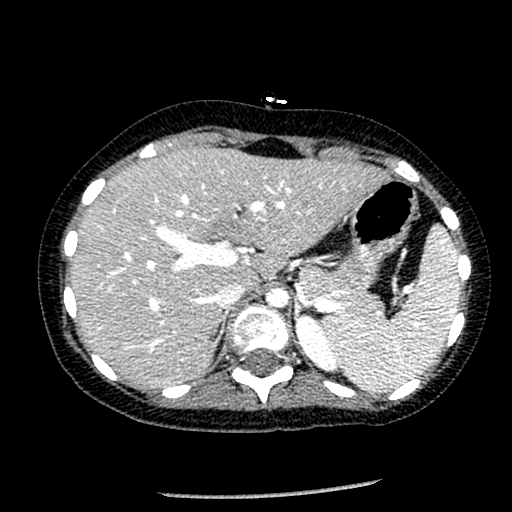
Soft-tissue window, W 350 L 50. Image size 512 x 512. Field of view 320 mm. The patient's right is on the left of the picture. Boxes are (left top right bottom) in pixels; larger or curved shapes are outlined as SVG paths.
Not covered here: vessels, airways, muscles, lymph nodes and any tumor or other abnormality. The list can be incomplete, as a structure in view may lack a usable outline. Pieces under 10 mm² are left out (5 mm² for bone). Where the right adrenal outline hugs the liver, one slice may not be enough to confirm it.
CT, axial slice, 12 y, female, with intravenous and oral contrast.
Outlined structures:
| Organ or tissue | Where |
|---|---|
| Liver | outline M200 146L232 147L272 159L359 162L385 170L391 176L368 192L314 245L292 256L280 269L260 279L254 288L235 283L215 293L213 300L222 314L211 340L209 366L202 374L167 388H144L115 372L82 335L72 285L76 243L90 204L111 178L145 158Z |
| Right adrenal gland | outline M225 311L227 313L225 328L219 340L215 353L212 357L211 350L221 328L219 326Z |
| Spinal canal | outline M258 346H265L271 348L275 351L280 359L279 365L264 376H259L251 372L244 366L245 355L249 351Z |
| Left adrenal gland | (293 293 303 319) |
| Left kidney | outline M302 314L313 317L317 322L333 356L336 365V368L334 370L327 371L320 368L304 352L296 334V321Z |
| Pancreas | outline M304 264H312L336 272L342 282L356 290L374 292L385 303V317L337 314L336 312L340 305L328 295H322L307 301L298 279V269Z |
| Spleen | outline M437 221L445 227L455 244L459 278L458 307L443 349L425 372L393 391L386 394L364 391L341 371L318 319L327 315L386 319L401 311L418 281L424 244L431 226Z |
| Stomach | outline M393 178H398L415 189V218L404 238L379 267L375 283L368 288L353 287L342 280L338 273L340 264L350 250V216L367 194Z |
| Bones | outline M67 287H69L72 290L75 301L76 314L74 317L71 316L67 311L63 300L64 290Z; outline M71 231H74L77 234V239L75 243L74 252L69 256L66 255L64 251V242L66 236Z; outline M99 179H102L104 181V184L99 192L90 203H83L82 197L84 192L92 182Z; outline M93 354L97 355L113 371L116 376L115 379H110L95 366L92 359Z; (140 144 155 157); outline M178 385H188L190 387L184 394L176 398H170L163 394V390Z; outline M284 366H289L292 369L291 377L285 381L275 383L269 389L267 398L264 402L261 400L253 388L235 380L232 375L233 371L236 368H239L248 371L253 376L258 378H264L272 375Z; outline M250 306L262 307L276 314L283 321L288 337L281 348L273 350L261 346L247 352H239L236 349L233 338V324L238 316Z; outline M325 381H329L349 388L354 392V394L349 397L339 396L325 386Z; outline M414 379L419 380V383L418 386L411 392L401 398H389L397 388L406 382H409Z; outline M401 161L409 165L417 174V181H412L395 170L398 167V163Z; outline M444 207L449 208L455 214L458 221V225L455 229L448 227L444 221L441 214V210Z; outline M459 313H461L464 318L462 328L455 340L450 345H448V336L452 322L454 317Z; outline M461 255L466 256L470 264V272L468 276L463 280L460 277L458 271V258Z |
| Skin surface | outline M192 100H229L249 104L271 100L292 108L339 110L370 118L412 142L464 196L475 213L487 245L491 271L489 305L467 361L445 390L427 406L404 419L384 425H342L266 433L186 431L142 423L114 411L85 393L67 374L48 338L38 294V252L48 216L73 176L112 139L152 112Z |